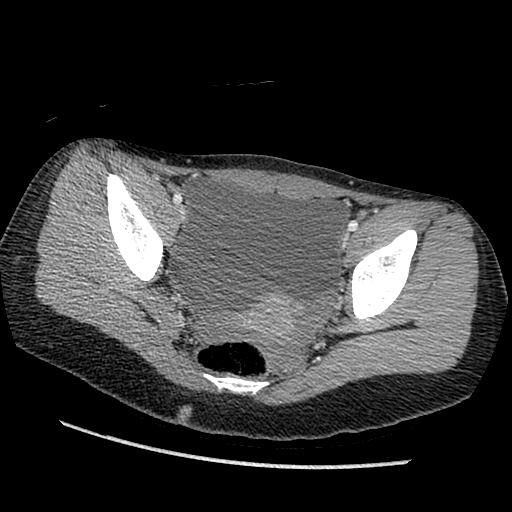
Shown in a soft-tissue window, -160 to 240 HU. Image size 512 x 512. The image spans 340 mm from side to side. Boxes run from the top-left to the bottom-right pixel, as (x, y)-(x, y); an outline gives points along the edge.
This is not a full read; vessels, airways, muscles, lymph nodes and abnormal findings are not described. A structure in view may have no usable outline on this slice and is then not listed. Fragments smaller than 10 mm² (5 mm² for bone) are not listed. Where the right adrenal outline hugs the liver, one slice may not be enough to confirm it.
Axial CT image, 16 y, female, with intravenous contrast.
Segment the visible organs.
- Bladder: outline (191, 175) (200, 175) (261, 196) (272, 195) (295, 201) (343, 200) (349, 206) (350, 214) (340, 238) (340, 278) (331, 299) (311, 306) (294, 300) (287, 293) (269, 289) (245, 311) (227, 316) (207, 313) (184, 302) (172, 287) (167, 262) (186, 216) (183, 182); area 82.7 cm²
- Rectum: outline (230, 341) (248, 341) (256, 345) (268, 363) (267, 375) (260, 379) (254, 379) (214, 374) (204, 370) (196, 363) (194, 351) (197, 347) (205, 344); area 10.1 cm²
- Uterus with cervix: outline (268, 291) (276, 291) (285, 294) (295, 304) (296, 317) (293, 332) (290, 339) (285, 342) (279, 342) (263, 333) (250, 329) (245, 324) (246, 318) (254, 304); area 8.5 cm²
- Bone: outline (110, 174) (116, 175) (122, 181) (130, 197) (136, 202) (138, 209) (162, 241) (160, 264) (148, 280) (139, 278) (129, 268) (114, 241) (108, 217) (107, 178); outline (204, 374) (208, 374) (215, 378) (230, 377) (253, 382) (267, 382) (267, 384) (255, 392) (249, 390) (234, 391) (227, 387) (219, 388) (211, 380) (205, 377); outline (408, 229) (415, 231) (417, 240) (404, 286) (382, 312) (362, 319) (356, 317) (351, 297) (351, 280) (355, 267) (367, 255) (387, 245)
- Body surface (skin): outline (84, 138) (111, 138) (176, 154) (274, 156) (371, 182) (441, 196) (457, 203) (487, 237) (507, 290) (507, 304) (495, 344) (475, 386) (464, 399) (451, 407) (390, 427) (317, 440) (257, 441) (201, 433) (160, 421) (31, 355) (17, 343) (1, 296) (1, 233) (44, 163) (64, 146)